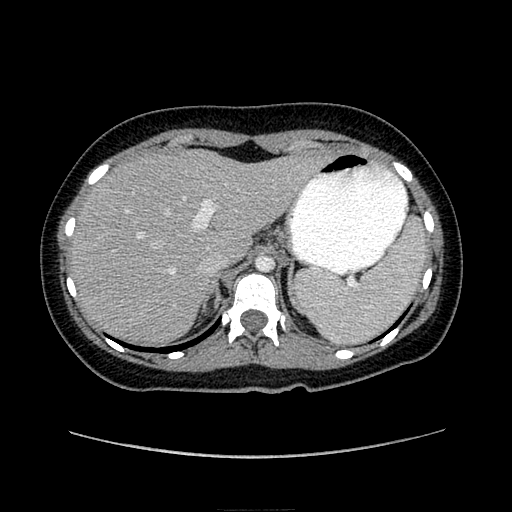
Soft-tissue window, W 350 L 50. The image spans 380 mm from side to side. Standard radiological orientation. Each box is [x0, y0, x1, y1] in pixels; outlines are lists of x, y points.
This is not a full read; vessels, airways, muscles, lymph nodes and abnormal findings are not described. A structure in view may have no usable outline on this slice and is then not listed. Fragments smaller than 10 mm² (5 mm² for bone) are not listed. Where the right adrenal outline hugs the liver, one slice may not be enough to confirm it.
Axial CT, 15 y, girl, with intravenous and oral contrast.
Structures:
- Liver: outline 160,148 209,150 241,163 320,149 326,150 328,155 301,184 286,209 253,233 247,250 217,274 205,290 190,327 174,339 146,341 116,333 89,312 76,286 73,248 82,212 102,181 131,156
- Spinal canal: outline 248,310 258,310 263,312 267,316 266,323 259,329 245,328 242,325 240,318 241,315
- Stomach: outline 344,153 375,158 394,170 405,184 407,213 395,239 375,262 352,273 338,274 305,263 295,255 288,241 287,222 304,186 325,164
- Spleen: outline 410,214 420,218 425,243 419,282 405,308 389,326 364,341 340,344 326,338 297,302 293,285 297,271 310,267 328,272 345,284 357,280 391,250
- Bones: [65, 218, 75, 235]; [67, 278, 76, 295]; outline 104,165 107,165 107,169 104,174 95,182 90,183 88,180 93,171 100,166; [106, 339, 123, 351]; [169, 352, 183, 359]; outline 251,274 264,276 271,282 275,292 276,309 285,318 283,327 279,319 276,322 275,332 278,341 277,345 263,332 263,328 268,322 268,317 259,309 250,307 241,313 239,319 244,330 230,342 229,333 232,320 230,318 225,323 222,322 223,315 234,305 236,288 239,281; [336, 349, 352, 358]; [381, 329, 397, 345]; outline 394,163 398,163 404,166 410,172 411,179 406,180 402,177 395,168; [422, 269, 431, 288]; [424, 212, 434, 231]
- Skin surface: outline 288,102 342,104 374,114 403,133 435,172 455,213 463,260 457,307 443,339 428,355 417,361 354,383 319,391 135,391 98,376 77,357 57,330 46,305 40,273 44,222 72,167 102,134 140,114 181,106 261,106